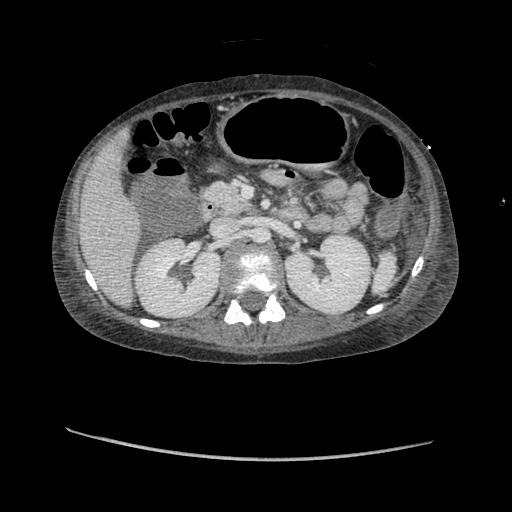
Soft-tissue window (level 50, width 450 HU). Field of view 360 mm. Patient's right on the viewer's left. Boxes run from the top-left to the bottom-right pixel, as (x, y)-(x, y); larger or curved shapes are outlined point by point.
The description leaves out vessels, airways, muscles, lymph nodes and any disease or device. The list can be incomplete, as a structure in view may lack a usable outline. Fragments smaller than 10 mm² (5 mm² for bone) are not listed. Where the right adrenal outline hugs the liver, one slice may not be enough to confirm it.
Axial CT, boy, 12 years old.
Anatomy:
[{"structure": "liver", "location": ["outline (125, 126) (129, 128) (130, 135) (120, 159) (119, 180) (123, 194) (137, 212) (140, 228) (140, 238) (130, 266) (134, 300) (128, 308) (119, 307) (108, 299) (88, 268) (79, 241) (79, 212) (86, 176) (100, 147)"]},
{"structure": "large bowel", "location": ["outline (167, 155) (179, 157) (185, 165) (200, 223) (196, 229) (185, 234) (155, 236) (144, 228) (138, 210) (129, 196) (130, 178) (124, 171) (124, 164) (133, 156)", "outline (196, 101) (208, 101) (212, 106) (211, 123) (201, 141) (180, 147) (162, 144) (150, 149) (137, 148) (132, 144) (132, 132) (141, 118)", "outline (370, 122) (380, 124) (391, 131) (400, 141) (407, 157) (405, 211) (397, 233) (390, 239) (379, 237) (375, 228) (376, 215) (383, 201) (372, 191) (351, 161) (354, 144)"]},
{"structure": "right kidney", "location": ["outline (169, 238) (182, 239) (189, 246) (186, 256) (190, 259) (196, 256) (196, 252) (203, 250) (215, 251) (220, 257) (219, 280) (211, 300) (197, 312) (178, 318) (165, 318) (146, 311) (140, 303) (134, 284) (136, 267) (145, 252) (152, 245)"]},
{"structure": "duodenum", "location": ["(201, 198)-(217, 223)"]},
{"structure": "pancreas", "location": ["outline (219, 180) (231, 186) (247, 199) (253, 205) (255, 210) (254, 213) (226, 215) (220, 211) (216, 203) (206, 199) (202, 195) (205, 188) (209, 184)"]},
{"structure": "stomach", "location": ["outline (275, 93) (321, 100) (347, 118) (349, 143) (338, 163) (326, 168) (321, 175) (308, 175) (283, 163) (241, 163) (226, 154) (217, 136) (222, 117) (241, 102)"]},
{"structure": "vertebral canal", "location": ["(240, 291)-(266, 310)"]},
{"structure": "small bowel", "location": ["(258, 168)-(301, 187)", "outline (334, 177) (343, 178) (350, 186) (360, 180) (367, 188) (368, 204) (363, 209) (362, 219) (353, 228) (342, 233) (316, 234) (309, 231) (299, 219) (285, 222) (276, 216) (277, 209) (285, 204) (299, 204) (306, 209) (310, 216) (319, 212) (334, 215) (344, 200) (324, 200) (319, 191) (325, 180)"]},
{"structure": "left kidney", "location": ["outline (334, 234) (351, 237) (362, 244) (371, 263) (371, 276) (363, 297) (353, 308) (339, 314) (324, 313) (302, 301) (288, 286) (284, 267) (284, 260) (290, 254) (309, 249) (319, 250) (322, 241)"]},
{"structure": "spleen", "location": ["(372, 250)-(397, 295)"]},
{"structure": "bone", "location": ["(85, 270)-(96, 289)", "(140, 319)-(159, 327)", "outline (233, 300) (235, 300) (238, 303) (241, 310) (247, 314) (251, 320) (247, 325) (241, 321) (229, 324) (224, 320) (230, 304)", "(241, 256)-(268, 267)", "outline (261, 274) (264, 274) (269, 283) (271, 285) (274, 284) (275, 286) (266, 292) (261, 290) (252, 283) (242, 283) (244, 280) (252, 276)", "(259, 295)-(284, 323)", "(367, 304)-(382, 313)", "(412, 257)-(423, 275)"]},
{"structure": "body surface (skin)", "location": ["outline (250, 74) (315, 76) (356, 90) (391, 111) (427, 146) (445, 185) (459, 261) (453, 293) (430, 325) (404, 341) (376, 351) (304, 363) (240, 364) (196, 361) (117, 345) (83, 328) (68, 312) (54, 279) (52, 236) (64, 185) (82, 150) (112, 120) (160, 92) (183, 84)"]}]